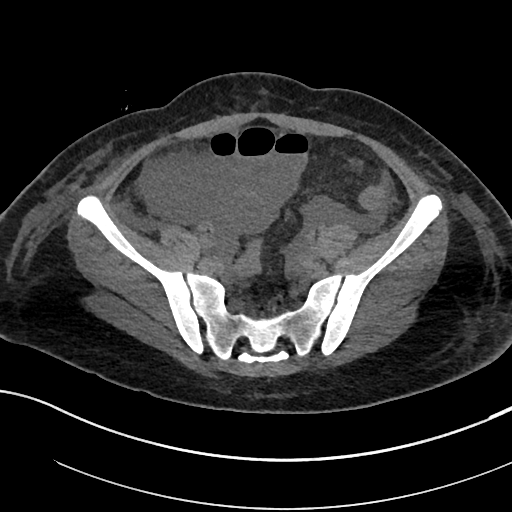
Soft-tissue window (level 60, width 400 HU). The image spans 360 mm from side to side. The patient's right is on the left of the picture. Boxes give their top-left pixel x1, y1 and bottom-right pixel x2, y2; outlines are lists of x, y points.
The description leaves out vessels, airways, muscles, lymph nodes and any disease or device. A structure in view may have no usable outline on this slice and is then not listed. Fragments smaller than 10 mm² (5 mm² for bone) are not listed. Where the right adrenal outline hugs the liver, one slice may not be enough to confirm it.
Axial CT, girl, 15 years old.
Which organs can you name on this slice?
Small intestine, large intestine and rectum.
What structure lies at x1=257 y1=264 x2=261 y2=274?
Rectum.
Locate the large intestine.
Outline [258, 236, 262, 237, 262, 240, 259, 248, 259, 262, 256, 266, 255, 273, 248, 277, 239, 275, 234, 269, 234, 261, 244, 249, 246, 243, 250, 239]; outline [368, 185, 379, 185, 384, 193, 383, 203, 379, 208, 375, 210, 365, 209, 359, 204, 357, 200, 359, 192].
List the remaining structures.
- Small intestine: outline [201, 221, 209, 222, 213, 225, 215, 229, 214, 243, 207, 249, 207, 251, 221, 260, 223, 265, 223, 271, 219, 275, 206, 275, 200, 273, 195, 269, 196, 265, 202, 257, 202, 253, 194, 232, 194, 227]; outline [246, 126, 299, 132, 308, 139, 310, 152, 297, 189, 273, 223, 259, 233, 234, 234, 222, 230, 213, 215, 204, 183, 203, 159, 212, 133]
- Bones: outline [88, 196, 93, 196, 100, 202, 119, 232, 143, 258, 161, 270, 181, 272, 189, 292, 189, 304, 197, 318, 202, 344, 200, 353, 193, 350, 179, 332, 160, 280, 120, 251, 93, 222, 78, 213, 78, 204]; outline [429, 195, 437, 196, 441, 202, 438, 214, 368, 281, 346, 334, 330, 353, 326, 355, 322, 351, 329, 314, 319, 325, 319, 333, 308, 351, 302, 355, 298, 353, 296, 343, 285, 334, 278, 335, 273, 346, 265, 351, 255, 350, 245, 335, 235, 339, 227, 358, 214, 351, 207, 336, 206, 320, 194, 304, 187, 277, 189, 273, 217, 281, 224, 289, 225, 310, 233, 316, 242, 314, 253, 321, 271, 320, 299, 310, 315, 283, 339, 275, 339, 285, 329, 310, 331, 313, 346, 276, 358, 275, 372, 266, 394, 243, 419, 201]; outline [281, 351, 284, 351, 288, 356, 285, 359, 280, 359, 277, 361, 261, 362, 254, 360, 251, 362, 247, 362, 241, 361, 238, 358, 244, 352, 250, 356, 269, 357, 278, 354]
- Skin surface: outline [234, 72, 267, 72, 314, 88, 343, 88, 376, 98, 442, 142, 485, 185, 511, 217, 509, 349, 464, 377, 428, 391, 362, 409, 334, 413, 239, 413, 193, 407, 153, 397, 111, 383, 37, 349, 0, 338, 1, 210, 53, 158, 85, 134, 127, 112, 162, 106, 203, 80]